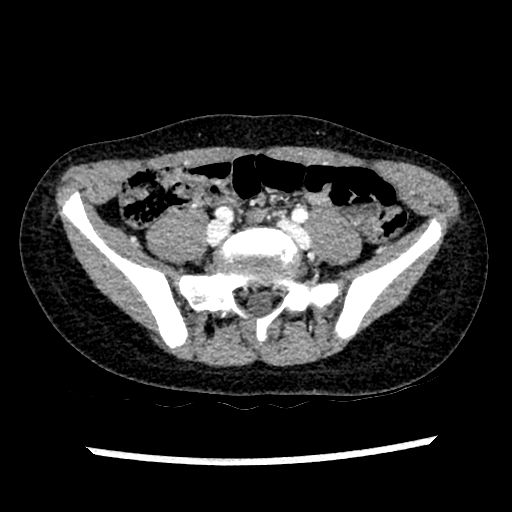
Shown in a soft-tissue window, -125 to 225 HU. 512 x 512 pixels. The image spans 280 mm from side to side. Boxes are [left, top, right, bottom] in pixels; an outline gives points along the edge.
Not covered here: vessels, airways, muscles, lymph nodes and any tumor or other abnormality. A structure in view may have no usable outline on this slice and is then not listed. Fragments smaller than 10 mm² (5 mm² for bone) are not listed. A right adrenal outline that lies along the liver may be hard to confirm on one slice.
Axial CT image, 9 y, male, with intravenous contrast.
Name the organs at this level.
Large intestine and small intestine.
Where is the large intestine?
Outline 219,161 230,163 229,176 221,181 203,184 190,205 169,209 143,230 131,229 122,221 118,210 118,192 123,181 133,172 149,167 191,166; outline 394,202 405,206 411,214 411,218 407,227 398,235 383,243 370,243 368,238 372,228 380,217 385,206 391,205.
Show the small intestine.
Outline 254,151 294,162 369,166 393,184 395,197 381,208 365,236 338,210 307,203 306,196 299,189 292,193 263,189 248,204 258,208 269,205 265,218 259,224 244,222 239,204 202,205 196,201 204,185 223,182 232,175 232,161 236,156.
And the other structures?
- Bones: outline 75,193 79,195 94,231 111,250 134,264 156,270 164,276 187,332 185,340 180,345 172,347 164,340 150,308 137,288 64,213 65,203; outline 219,273 224,275 237,274 247,277 245,283 232,291 237,311 233,309 209,310 194,308 180,290 180,279 184,276 211,276; outline 254,228 271,228 281,231 294,243 296,247 296,251 291,260 285,262 277,254 245,255 238,253 230,257 227,257 224,254 222,249 228,238 239,232; outline 283,280 289,280 297,284 301,284 309,289 322,284 334,284 337,287 337,294 329,302 321,306 310,302 303,309 291,309 284,307 268,324 263,339 259,339 256,332 257,321 278,309 288,293 288,288 282,283; outline 432,221 437,222 440,227 439,238 381,291 351,335 347,337 340,336 336,330 336,325 353,281 359,276 384,266 407,251 420,238
- Skin surface: outline 214,114 293,114 320,118 423,153 458,176 471,194 483,223 487,242 487,274 469,327 441,365 415,383 379,396 227,396 184,392 138,383 111,373 82,355 54,328 28,285 19,248 24,209 41,177 58,158 74,148